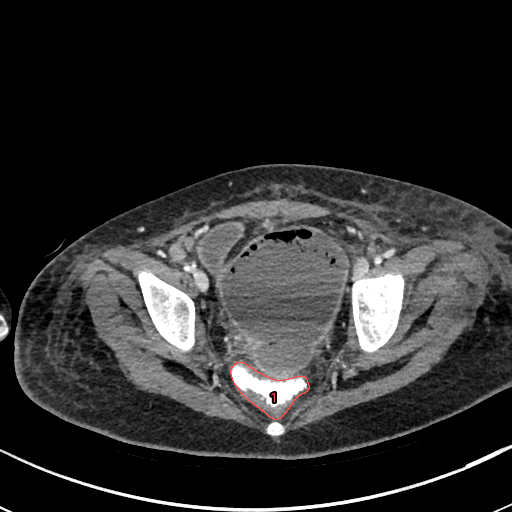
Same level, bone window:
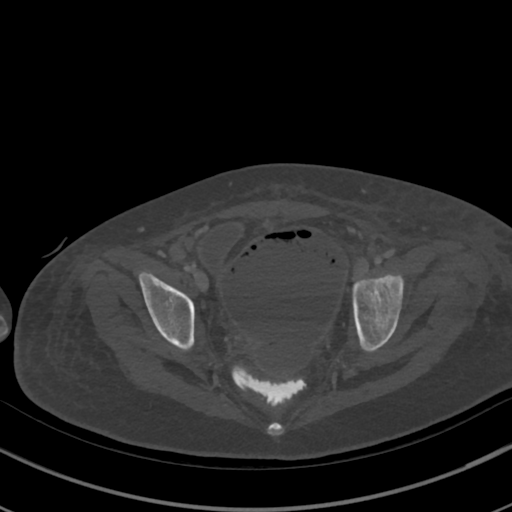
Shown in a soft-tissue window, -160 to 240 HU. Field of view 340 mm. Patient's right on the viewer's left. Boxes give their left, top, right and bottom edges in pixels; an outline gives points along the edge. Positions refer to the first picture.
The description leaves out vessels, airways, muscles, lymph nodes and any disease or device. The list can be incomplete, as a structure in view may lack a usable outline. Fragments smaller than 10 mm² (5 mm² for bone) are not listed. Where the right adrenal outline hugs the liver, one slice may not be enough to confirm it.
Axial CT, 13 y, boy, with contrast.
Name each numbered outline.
1: rectum
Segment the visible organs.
The rectum is at outline (236, 362) (243, 362) (258, 372) (276, 380) (304, 376) (307, 379) (309, 388) (293, 401) (280, 418) (274, 419) (249, 401) (238, 390) (230, 374) (230, 369). Skeleton: outline (144, 271) (183, 292) (193, 302) (194, 342) (190, 348) (183, 350) (175, 346) (163, 337) (156, 328) (144, 300) (138, 278) (138, 275); left=267, top=422, right=282, bottom=434; outline (386, 274) (399, 274) (403, 280) (397, 325) (384, 344) (373, 351) (366, 351) (360, 345) (356, 332) (352, 288) (360, 279) (376, 278). Outer skin contour: outline (265, 164) (330, 166) (401, 180) (458, 198) (508, 224) (511, 227) (511, 388) (404, 437) (364, 449) (300, 461) (200, 457) (137, 447) (68, 423) (37, 405) (24, 392) (16, 376) (14, 344) (7, 322) (49, 260) (90, 230) (136, 206) (224, 172).